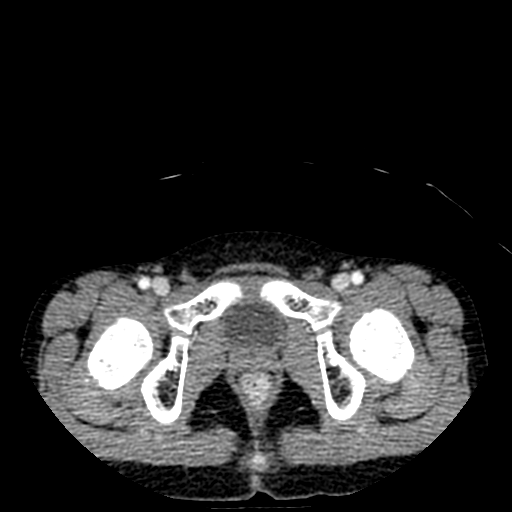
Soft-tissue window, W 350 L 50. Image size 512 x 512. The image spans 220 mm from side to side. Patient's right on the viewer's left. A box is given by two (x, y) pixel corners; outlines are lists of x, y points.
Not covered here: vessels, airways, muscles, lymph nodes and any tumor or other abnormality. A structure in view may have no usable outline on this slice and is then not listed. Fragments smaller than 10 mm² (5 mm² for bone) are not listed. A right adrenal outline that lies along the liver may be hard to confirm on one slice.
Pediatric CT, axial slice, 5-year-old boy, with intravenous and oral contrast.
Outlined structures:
[{"structure": "right proximal femur", "location": ["outline (118, 318) (129, 318) (143, 325) (151, 338) (152, 353) (148, 362) (122, 385) (115, 389) (104, 389) (92, 377) (88, 368) (88, 359) (101, 335)"]},
{"structure": "urinary bladder", "location": ["(224, 299)-(285, 348)"]},
{"structure": "prostate", "location": ["(235, 349)-(280, 373)"]},
{"structure": "left proximal femur", "location": ["outline (375, 308) (382, 308) (397, 318) (413, 348) (411, 364) (397, 381) (384, 379) (360, 366) (352, 354) (350, 345) (352, 329) (364, 314)"]},
{"structure": "other bones", "location": ["outline (175, 336) (186, 338) (188, 341) (186, 350) (188, 359) (183, 380) (181, 408) (178, 416) (173, 421) (162, 423) (150, 413) (141, 387) (148, 374) (168, 356) (172, 338)", "outline (222, 282) (237, 285) (241, 294) (233, 299) (219, 315) (212, 319) (196, 322) (191, 327) (190, 333) (186, 333) (170, 324) (165, 313) (166, 309) (186, 303) (209, 287)", "outline (272, 281) (289, 283) (309, 296) (335, 303) (339, 306) (339, 309) (330, 323) (315, 330) (306, 319) (286, 315) (270, 300) (261, 295) (263, 286)", "outline (327, 331) (331, 333) (331, 342) (335, 351) (360, 373) (365, 381) (358, 407) (348, 418) (343, 420) (332, 417) (325, 401) (323, 380) (317, 354) (318, 341) (316, 338)"]},
{"structure": "outer skin contour", "location": ["outline (248, 230) (283, 232) (345, 252) (425, 264) (456, 279) (474, 304) (483, 335) (485, 360) (469, 396) (448, 424) (419, 452) (393, 471) (359, 489) (340, 495) (292, 501) (257, 500) (241, 504) (167, 495) (123, 474) (86, 447) (55, 414) (28, 371) (22, 351) (26, 324) (36, 301) (58, 279) (89, 268) (156, 258) (215, 234)"]}]